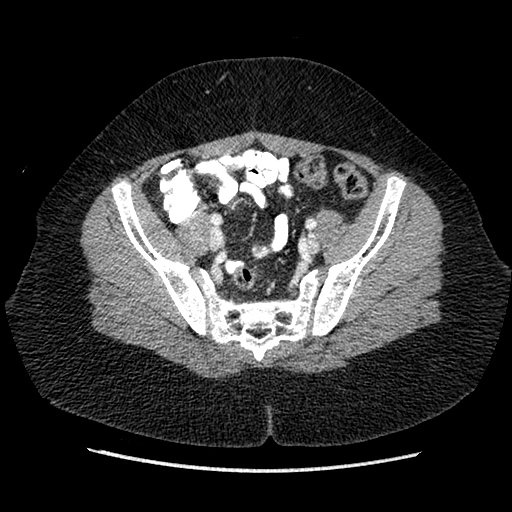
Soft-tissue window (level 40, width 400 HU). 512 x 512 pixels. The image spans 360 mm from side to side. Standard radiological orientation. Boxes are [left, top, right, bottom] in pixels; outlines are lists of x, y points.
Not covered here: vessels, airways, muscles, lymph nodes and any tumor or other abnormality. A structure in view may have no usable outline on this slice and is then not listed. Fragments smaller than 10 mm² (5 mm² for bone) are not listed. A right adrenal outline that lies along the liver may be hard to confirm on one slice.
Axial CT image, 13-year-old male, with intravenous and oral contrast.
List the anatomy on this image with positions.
Small bowel: outline 248,149 268,152 278,159 285,157 288,160 287,181 294,190 291,198 286,199 277,191 281,185 277,179 261,190 269,204 265,208 260,208 248,193 242,191 224,204 218,198 216,183 209,177 198,175 192,170 199,162 227,154 241,155; [225, 259, 245, 273]; outline 279,214 285,214 287,216 287,240 285,245 280,250 270,252 261,258 254,257 252,255 252,246 254,244 268,245 272,241 274,236 274,219
Large bowel: [159, 157, 199, 223]; [234, 267, 262, 289]; [294, 153, 328, 189]; [334, 162, 368, 200]
Bone: outline 123,181 131,188 133,208 147,240 164,258 188,266 188,273 206,305 208,298 202,286 200,269 207,272 214,292 234,305 294,301 300,295 302,279 317,270 317,285 304,335 294,341 281,339 258,360 238,340 217,341 211,333 213,324 208,313 204,318 205,333 193,329 179,312 156,269 135,248 125,232 112,192 112,188 with a hole 229,309 237,309 241,313 240,321 244,326 238,336 225,321 224,315 with a hole 282,310 291,312 292,320 276,336 275,325 281,324 271,322 274,314 with a hole 257,321 267,321 267,326 272,329 259,340 245,332 252,322; outline 391,177 405,183 392,228 385,241 360,270 343,313 336,324 326,333 314,335 312,329 315,307 329,269 353,257 367,241 374,228 387,181
Body surface (skin): outline 266,56 311,60 355,81 447,164 472,194 489,240 510,267 509,298 497,338 479,379 453,407 415,427 362,443 325,448 287,447 273,442 240,448 180,445 119,431 58,409 44,397 32,379 14,338 7,308 32,249 41,203 76,157 108,123 162,78 203,62